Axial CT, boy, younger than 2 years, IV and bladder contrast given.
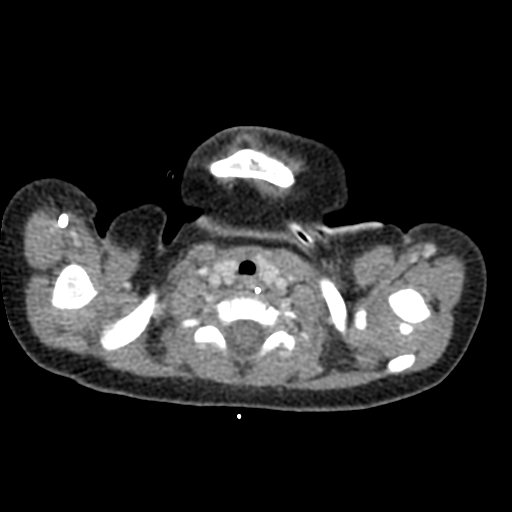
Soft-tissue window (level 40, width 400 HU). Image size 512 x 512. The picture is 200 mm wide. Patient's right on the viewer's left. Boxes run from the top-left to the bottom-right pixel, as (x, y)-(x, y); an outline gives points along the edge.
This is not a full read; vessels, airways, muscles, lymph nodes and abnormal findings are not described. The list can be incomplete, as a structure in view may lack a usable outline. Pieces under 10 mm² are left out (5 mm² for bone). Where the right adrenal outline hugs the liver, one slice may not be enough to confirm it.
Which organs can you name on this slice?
Spinal canal and esophagus.
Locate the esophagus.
At (234, 277)-(265, 294).
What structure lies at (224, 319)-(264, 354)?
Spinal canal.
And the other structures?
- Bones: (52, 264)-(96, 309); outline (152, 294) (155, 297) (153, 302) (154, 307) (143, 330) (134, 339) (126, 344) (114, 349) (107, 349) (102, 343) (102, 338) (105, 335) (105, 332) (111, 329) (118, 321) (131, 313); (183, 320)-(197, 326); (194, 325)-(225, 348); outline (244, 149) (259, 152) (268, 158) (281, 163) (291, 172) (293, 181) (288, 186) (282, 187) (264, 179) (239, 176) (224, 177) (217, 176) (212, 172) (211, 166) (213, 163) (225, 159); (217, 298)-(279, 325); (262, 330)-(294, 352); (283, 310)-(295, 317); outline (324, 280) (330, 282) (334, 286) (343, 300) (345, 306) (345, 318) (344, 328) (342, 331) (333, 322) (330, 309) (323, 295) (321, 282); (356, 310)-(365, 329); (388, 354)-(414, 371); (389, 288)-(429, 323); (400, 323)-(411, 333)
- Skin surface: outline (237, 126) (278, 128) (307, 136) (328, 147) (345, 171) (345, 207) (352, 218) (401, 226) (445, 224) (461, 231) (475, 243) (483, 257) (486, 276) (480, 317) (461, 358) (437, 384) (393, 402) (351, 410) (198, 406) (96, 390) (44, 368) (23, 349) (1, 305) (5, 302) (0, 271) (1, 208) (27, 184) (43, 178) (56, 178) (82, 190) (103, 215) (116, 215) (136, 206) (155, 206) (175, 216) (181, 210) (182, 173) (192, 153) (211, 136)